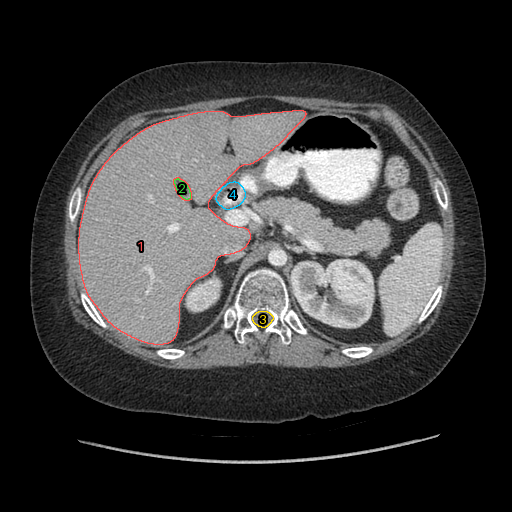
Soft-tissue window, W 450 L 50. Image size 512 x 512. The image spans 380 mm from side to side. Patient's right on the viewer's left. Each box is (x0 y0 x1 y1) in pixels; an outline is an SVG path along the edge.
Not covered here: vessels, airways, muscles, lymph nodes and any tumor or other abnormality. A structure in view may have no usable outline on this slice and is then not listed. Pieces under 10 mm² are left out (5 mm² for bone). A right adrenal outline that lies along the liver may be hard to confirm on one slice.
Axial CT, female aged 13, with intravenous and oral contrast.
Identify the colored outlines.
1: liver
2: gallbladder
3: spinal canal
4: duodenum
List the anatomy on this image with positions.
Liver: outline M292 110H303L306 114L272 150L253 163L240 166L209 200L208 207L218 217L228 224L248 229L250 239L241 250L219 256L213 269L190 285L179 303V322L173 340L163 344L147 343L108 322L84 287L78 237L88 191L109 157L145 128L179 116L204 111L245 116Z with a hole M177 177L188 185L190 199L185 200L177 193L173 183Z; 158.9 cm²
Gallbladder: (174 178 190 199); 1.3 cm²
Right kidney: (184 270 223 314); 6.2 cm²
Duodenum: (215 181 245 209); 3.5 cm²
Stomach: outline M317 114L347 116L371 134L379 148L381 163L370 192L355 203L333 202L320 197L300 175L289 187L271 188L251 196L239 175L260 166L299 125Z; 44.7 cm²
Spinal canal: (252 311 273 327)
Pancreas: outline M274 196L302 200L316 208L329 221L348 230L369 219L383 220L390 229L389 240L378 253H337L289 223L264 218L256 208L257 204L264 198Z; 20.5 cm²
Left kidney: outline M341 259L361 263L369 271L374 288L373 304L368 317L353 327L331 325L307 313L297 301L291 284V275L298 263L313 261L326 270L333 261Z; 25.2 cm²
Left adrenal gland: (292 245 315 254)
Spleen: outline M428 222H436L441 228L439 279L414 322L400 334L391 337L383 327L378 280L386 267L401 261L406 243Z; 25.5 cm²
Large intestine: (384 153 419 220); 9.7 cm²
Bones: (69 189 81 219); outline M82 294L85 295L91 302L105 324V326L97 322L88 313L82 302Z; (158 349 183 359); outline M260 270H269L282 279L288 300L285 313L293 311L305 329V333H300L284 319L282 322L290 331L291 343H284L281 336L274 331H266V328L274 320L273 315L267 309H257L251 315V321L257 330L247 331L243 335V342L238 340L235 331L237 315L229 327L224 325L226 311L231 309L237 312L235 304L241 284L248 275L250 276Z; (343 347 371 357); outline M439 286L441 287V294L439 300L432 310L423 319L420 320L424 308Z; (433 180 447 208)
Skin surface: outline M215 60L233 63L324 62L382 74L404 87L421 103L456 150L471 181L479 210L485 255L483 295L473 324L453 356L433 380L415 393L373 409L337 417L243 423L113 407L77 390L50 363L34 325L30 254L36 207L54 162L92 108L123 81L159 66Z